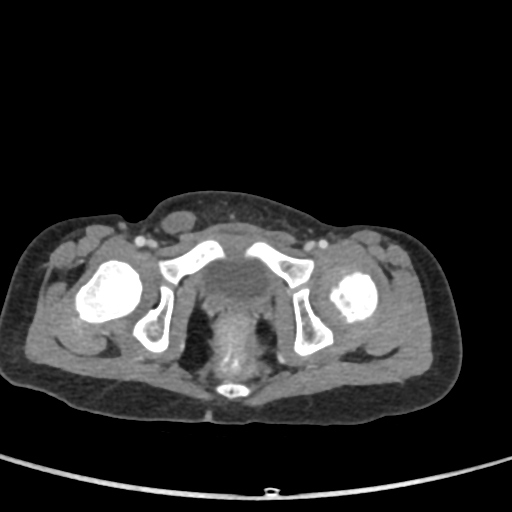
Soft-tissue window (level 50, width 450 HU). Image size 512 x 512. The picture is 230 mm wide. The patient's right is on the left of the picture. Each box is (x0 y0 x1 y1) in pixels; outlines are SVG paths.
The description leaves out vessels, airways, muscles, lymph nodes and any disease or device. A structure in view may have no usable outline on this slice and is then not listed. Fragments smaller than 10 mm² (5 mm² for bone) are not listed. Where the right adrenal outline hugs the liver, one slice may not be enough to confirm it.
Axial CT, 2 y, male, contrast given.
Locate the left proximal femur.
At (326 268 378 321).
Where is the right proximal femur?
Outline M112 259L128 263L138 275L141 281L138 303L131 312L120 317L100 322L86 321L81 318L76 310L75 303L78 292L104 262Z.
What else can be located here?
Urinary bladder: outline M227 256H253L261 259L268 266L272 275V285L264 301L250 306H233L204 292L198 281V274L210 261Z
Rectum: outline M226 308L246 310L255 318L253 328L257 341L258 362L254 373L244 380L224 379L213 370V322Z
Other bones: outline M164 288H168L173 296V303L167 332V345L161 351H152L137 338L134 333V328L143 317L159 305L162 290Z; outline M209 240L217 243L220 246L222 254L219 257L212 259L196 271L182 276L175 282L169 281L164 276L161 270L162 263L182 256L199 244Z; (221 384 246 395); outline M259 242L282 254L307 260L312 264V270L302 286L307 292V300L311 311L331 333V341L326 346L305 355L299 353L296 349L294 296L297 289L273 271L264 261L249 253L250 248Z
Skin surface: outline M210 190L261 196L332 224L392 228L420 242L445 275L459 321L461 364L450 389L437 401L419 410L354 425H218L107 417L1 380V295L20 257L36 236L50 226L72 218L95 215L137 218L171 197Z